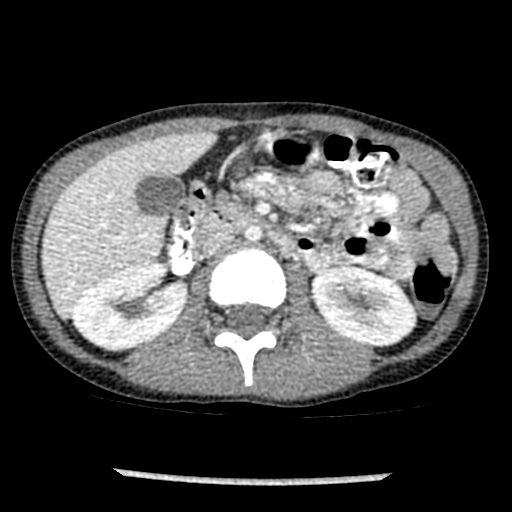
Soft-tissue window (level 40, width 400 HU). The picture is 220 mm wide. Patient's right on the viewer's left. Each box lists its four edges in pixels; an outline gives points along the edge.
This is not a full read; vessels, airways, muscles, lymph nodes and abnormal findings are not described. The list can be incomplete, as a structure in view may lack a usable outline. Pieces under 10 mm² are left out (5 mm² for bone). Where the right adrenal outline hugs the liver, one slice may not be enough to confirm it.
CT, axial slice, female aged 4, with intravenous and oral contrast.
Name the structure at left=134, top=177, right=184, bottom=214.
Gallbladder.
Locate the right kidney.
Outline (150, 260) (161, 260) (166, 265) (160, 280) (162, 286) (181, 281) (187, 287) (185, 303) (171, 326) (156, 337) (124, 350) (107, 350) (89, 341) (72, 319) (72, 311) (81, 295) (94, 283).
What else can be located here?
- Liver: outline (184, 132) (213, 132) (218, 136) (181, 173) (143, 176) (132, 187) (135, 207) (141, 213) (168, 217) (160, 252) (156, 256) (133, 261) (90, 283) (63, 320) (50, 298) (41, 262) (44, 228) (55, 202) (80, 173) (110, 152)
- Large bowel: outline (193, 176) (203, 179) (211, 187) (213, 194) (203, 208) (191, 244) (190, 261) (193, 267) (183, 275) (174, 276) (171, 274) (167, 263) (167, 238) (172, 220) (187, 198) (190, 179); outline (267, 129) (338, 132) (384, 142) (398, 149) (401, 156) (387, 178) (375, 187) (358, 185) (330, 167) (254, 168) (228, 180) (218, 179) (218, 172) (229, 151); outline (442, 246) (451, 246) (456, 253) (457, 265) (453, 288) (441, 312) (433, 319) (427, 319) (418, 315) (414, 303) (410, 285) (410, 267) (412, 260) (418, 255)
- Duodenum: outline (217, 194) (252, 210) (288, 232) (299, 236) (315, 237) (321, 244) (321, 252) (315, 265) (307, 267) (286, 257) (274, 241) (252, 222) (211, 255) (204, 258) (197, 257) (195, 243) (200, 221)
- Small bowel: outline (404, 164) (415, 172) (429, 195) (430, 207) (423, 216) (427, 218) (432, 212) (443, 214) (452, 241) (415, 251) (403, 267) (403, 281) (356, 264) (336, 264) (318, 270) (326, 253) (324, 240) (316, 234) (297, 233) (282, 223) (287, 220) (308, 222) (311, 220) (308, 215) (303, 212) (291, 215) (259, 200) (249, 204) (224, 188) (230, 181) (270, 169) (294, 174) (330, 170) (359, 188) (377, 189)
- Vertebral canal: left=228, top=308, right=263, bottom=336
- Left kidney: outline (335, 268) (365, 268) (399, 285) (416, 312) (411, 330) (393, 343) (368, 345) (353, 341) (331, 328) (314, 303) (312, 282) (318, 274)
- Bone: outline (259, 250) (271, 256) (283, 273) (285, 282) (283, 300) (273, 307) (248, 301) (237, 304) (220, 304) (215, 301) (209, 293) (215, 268) (228, 255) (233, 255) (238, 251) (251, 253); outline (264, 331) (268, 331) (273, 336) (275, 339) (275, 344) (273, 347) (261, 347) (254, 354) (251, 368) (252, 383) (250, 385) (247, 385) (245, 383) (244, 370) (237, 353) (229, 346) (216, 345) (214, 341) (217, 336) (224, 332) (234, 333) (247, 341) (260, 332)
- Body surface (skin): outline (224, 101) (306, 101) (358, 110) (418, 130) (438, 141) (459, 160) (481, 202) (487, 225) (489, 263) (477, 313) (462, 340) (444, 360) (409, 381) (314, 407) (285, 408) (249, 403) (202, 405) (143, 401) (105, 391) (69, 372) (40, 345) (20, 311) (10, 261) (18, 208) (37, 170) (62, 146) (101, 126) (167, 106)